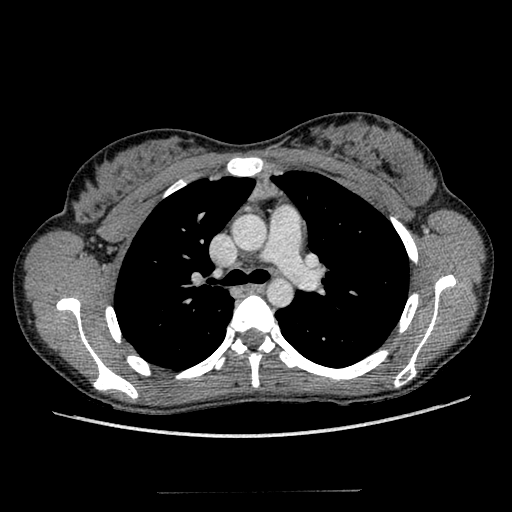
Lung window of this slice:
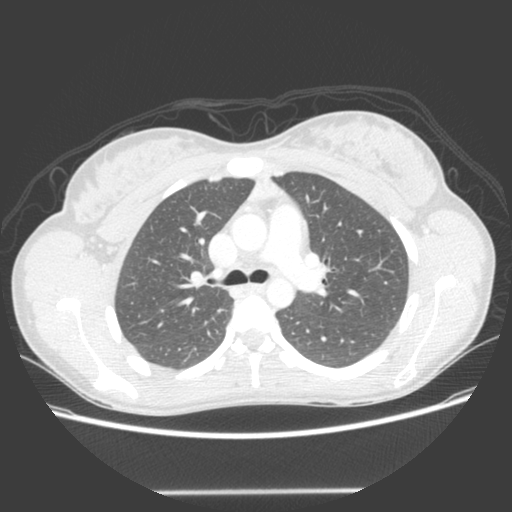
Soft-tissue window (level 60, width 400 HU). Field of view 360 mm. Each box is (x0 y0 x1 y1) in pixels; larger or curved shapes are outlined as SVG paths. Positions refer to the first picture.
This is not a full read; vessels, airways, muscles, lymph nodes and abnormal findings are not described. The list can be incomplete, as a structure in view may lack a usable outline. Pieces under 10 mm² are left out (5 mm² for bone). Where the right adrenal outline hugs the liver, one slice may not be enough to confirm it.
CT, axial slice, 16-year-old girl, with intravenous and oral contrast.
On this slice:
[{"structure": "right breast", "location": ["outline M155 129L198 134L219 143L226 152H208L184 158L141 183L95 226L81 228L75 225L66 210V196L77 171L113 142Z"]},
{"structure": "right lung", "location": ["outline M224 178L248 179L253 184L246 198L221 228L208 240L202 237L198 240L203 248L206 267L192 271L180 286L196 289L208 286L226 292L231 304L223 336L211 352L189 365L173 367L155 363L125 336L118 320L116 291L124 261L140 229L160 203L195 182H218Z with a hole M198 211L206 212L199 224L195 222Z with a hole M186 297L193 299L188 305L180 302Z"]},
{"structure": "spinal canal", "location": ["(243 329 263 348)"]},
{"structure": "esophagus", "location": ["(243 284 255 292)"]},
{"structure": "left breast", "location": ["outline M343 112L365 113L391 120L428 149L443 182L441 201L431 214L422 219L391 185L359 165L317 151L266 141L310 120Z"]},
{"structure": "left lung", "location": ["outline M288 172L317 174L363 200L390 224L407 257V291L397 320L377 347L348 365L335 367L319 363L301 353L284 336L277 317V313L289 306L298 294L325 296L327 292L323 282L330 270L310 247L308 223L299 206L275 181Z"]},
{"structure": "bones", "location": ["outline M65 297L75 298L80 303L79 312L81 329L89 346L108 369L132 385L137 392L136 397L133 398L124 391L115 388L98 389L95 387L94 382L99 376L98 367L94 358L81 339L77 319L71 310H59L56 307V304Z", "outline M109 307L113 309L117 325L119 328L120 340L118 342L112 337L105 318V311Z", "(127 355 149 375)", "(164 180 185 195)", "outline M251 295L258 296L272 312L274 323L282 337L299 354L315 364L341 369L380 351L386 352V355L375 367L361 375L349 379H333L312 373L296 365L289 367L281 359L280 354L284 349L274 340L271 331L263 332L250 327L243 331L235 330L231 339L232 344L239 339L246 347L242 353L239 354L229 346L220 356L223 362L219 368L214 366L194 377H177L183 371L204 361L222 344L231 326L236 308Z", "(228 158 262 175)", "outline M253 353L261 356L257 369L259 383L256 387L252 384V367L249 360Z", "(259 336 274 352)", "outline M391 218H394L398 221L411 236L417 250V260L415 261L409 256L400 235L392 223Z", "outline M450 274L454 277L456 282L453 286H448L440 292L438 297V306L434 325L426 340L422 344L421 349L417 354L414 362V377L407 383L396 386L394 383L396 376L409 363L414 353V350L420 344L431 323L435 306V284L440 278Z", "outline M414 294H416L418 297V303L413 317L406 329L400 331V320L404 308L408 299Z"]},
{"structure": "skin surface", "location": ["outline M338 112L383 116L414 134L435 158L449 189L474 213L490 239L493 275L481 325L469 343L428 381L408 393L374 403H246L171 415H144L120 411L82 395L33 350L16 316L12 293L14 267L28 239L62 207L75 173L96 152L125 136L159 128L187 130L223 142L247 144L274 137L312 118Z"]}]